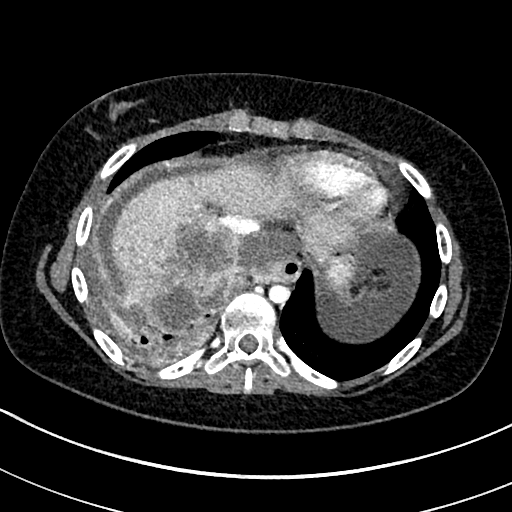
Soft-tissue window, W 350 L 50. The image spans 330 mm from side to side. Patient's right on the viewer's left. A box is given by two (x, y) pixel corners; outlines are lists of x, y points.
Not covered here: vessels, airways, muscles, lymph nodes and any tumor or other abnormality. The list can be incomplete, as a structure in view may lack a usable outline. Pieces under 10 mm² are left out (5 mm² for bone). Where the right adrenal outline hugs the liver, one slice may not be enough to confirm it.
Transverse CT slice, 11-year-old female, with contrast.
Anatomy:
Right breast: outline (132, 90) (149, 90) (169, 95) (183, 105) (185, 115) (173, 123) (124, 137) (93, 155) (83, 157) (76, 154) (68, 137) (75, 117) (105, 94); 20.0 cm²
Right lung: outline (187, 132) (211, 132) (216, 135) (213, 139) (207, 141) (196, 149) (180, 155) (173, 155) (165, 159) (157, 159) (142, 165) (132, 171) (116, 185) (111, 186) (114, 177) (120, 169) (143, 148) (157, 140); 7.2 cm²
Liver: outline (234, 165) (276, 175) (290, 186) (303, 208) (325, 212) (354, 229) (358, 236) (356, 246) (352, 249) (335, 248) (319, 264) (292, 221) (250, 217) (197, 202) (183, 214) (169, 236) (157, 283) (146, 290) (126, 289) (114, 262) (112, 237) (116, 222) (127, 204) (158, 180); 52.3 cm²
Spinal canal: (240, 335)-(257, 351)
Heart: outline (296, 147) (334, 149) (371, 163) (386, 176) (393, 188) (391, 207) (380, 219) (366, 225) (351, 223) (322, 209) (304, 207) (293, 187) (267, 166) (268, 157) (275, 152); 27.5 cm²
Left lung: outline (415, 193) (425, 202) (433, 222) (440, 261) (439, 281) (427, 316) (415, 336) (381, 366) (351, 379) (329, 377) (303, 361) (286, 342) (280, 329) (284, 306) (303, 272) (309, 271) (315, 318) (326, 336) (341, 344) (363, 345) (386, 335) (410, 309) (421, 283) (422, 262) (418, 248) (398, 227) (398, 220) (408, 209); 35.1 cm²
Esophagus: (281, 258)-(301, 281); 1.6 cm²
Stomach: (324, 250)-(356, 295); 5.0 cm²
Left breast: outline (436, 149) (458, 152) (477, 160) (491, 179) (493, 184) (491, 207) (481, 224) (470, 232) (458, 231) (434, 179) (420, 161) (425, 153); 16.0 cm²
Bones: (72, 268)-(87, 301); (76, 208)-(91, 244); outline (96, 330) (104, 333) (118, 347) (121, 352) (121, 363) (117, 363) (114, 361) (103, 350) (95, 338) (94, 333); outline (129, 145) (132, 145) (134, 147) (134, 150) (130, 156) (113, 172) (106, 176) (102, 176) (102, 170) (108, 160) (116, 152) (125, 146); outline (198, 350) (200, 350) (202, 353) (188, 373) (172, 379) (164, 378) (160, 375) (163, 369); outline (242, 294) (257, 294) (271, 307) (274, 316) (270, 327) (272, 347) (284, 360) (289, 370) (286, 375) (277, 373) (266, 362) (258, 358) (232, 361) (213, 373) (206, 370) (207, 362) (225, 345) (222, 316) (230, 303) with a hole (249, 333) (258, 341) (257, 348) (251, 353) (245, 352) (239, 347) (239, 340); (212, 340)-(218, 347); (245, 370)-(251, 388); outline (281, 339) (301, 361) (316, 372) (332, 380) (335, 383) (335, 385) (333, 387) (323, 387) (315, 384) (302, 376) (293, 366) (290, 356) (281, 349) (279, 344) (279, 341); outline (415, 339) (418, 339) (420, 343) (419, 347) (414, 354) (401, 366) (393, 371) (387, 372) (388, 365) (392, 359); outline (402, 164) (409, 165) (421, 175) (429, 188) (429, 195) (424, 196) (421, 194) (410, 180) (403, 174) (400, 169) (400, 166); (430, 286)-(447, 316); (436, 225)-(451, 261)
Skin surface: outline (206, 72) (274, 74) (376, 92) (438, 120) (458, 134) (481, 158) (497, 186) (510, 224) (510, 299) (489, 358) (475, 379) (457, 396) (413, 415) (353, 429) (286, 435) (228, 433) (169, 425) (106, 407) (38, 377) (14, 356) (1, 339) (0, 331) (1, 245) (24, 187) (45, 147) (76, 112) (112, 90) (155, 78)